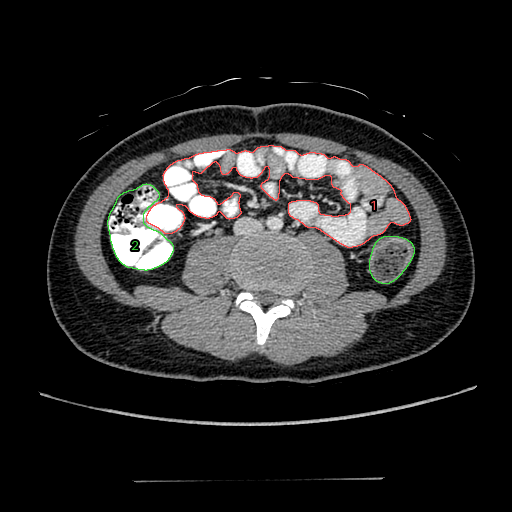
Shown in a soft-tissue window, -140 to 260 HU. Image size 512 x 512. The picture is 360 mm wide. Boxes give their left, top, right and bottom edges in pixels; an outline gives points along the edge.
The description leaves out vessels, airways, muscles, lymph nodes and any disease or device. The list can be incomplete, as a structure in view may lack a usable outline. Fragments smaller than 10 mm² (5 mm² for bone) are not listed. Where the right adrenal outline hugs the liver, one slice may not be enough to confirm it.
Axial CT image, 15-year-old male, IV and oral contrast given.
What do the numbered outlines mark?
1: small intestine
2: large intestine
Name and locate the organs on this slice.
Large intestine: outline (146, 183) (158, 191) (159, 198) (144, 212) (143, 222) (169, 240) (173, 245) (173, 251) (163, 264) (144, 270) (127, 267) (118, 260) (110, 241) (107, 220) (120, 194); left=369, top=236, right=414, bottom=283; about 26.7 cm² on this slice
Small intestine: outline (268, 145) (295, 150) (301, 155) (321, 153) (328, 158) (346, 159) (353, 166) (367, 166) (391, 185) (396, 197) (405, 205) (410, 221) (403, 225) (391, 222) (382, 233) (360, 245) (347, 247) (319, 229) (305, 226) (288, 213) (289, 202) (310, 200) (318, 204) (321, 214) (347, 214) (350, 204) (342, 197) (341, 191) (332, 186) (329, 175) (305, 179) (285, 173) (279, 181) (278, 198) (275, 200) (260, 186) (269, 176) (267, 166) (257, 177) (250, 178) (240, 175) (235, 167) (222, 174) (215, 161) (201, 173) (193, 171) (192, 179) (202, 195) (214, 198) (218, 204) (233, 192) (238, 192) (241, 213) (237, 217) (226, 218) (219, 211) (209, 218) (200, 217) (184, 205) (177, 204) (185, 218) (176, 231) (164, 233) (146, 221) (150, 208) (168, 195) (162, 175) (173, 162) (203, 152) (226, 149) (236, 153) (252, 152) (257, 147); about 61.2 cm² on this slice
Skeleton: outline (243, 292) (249, 293) (251, 295) (252, 300) (265, 313) (272, 308) (282, 304) (286, 300) (290, 300) (293, 303) (292, 307) (286, 315) (278, 317) (273, 322) (267, 337) (263, 343) (259, 343) (257, 340) (256, 324) (251, 314) (243, 310) (236, 301) (238, 296)
Outer skin contour: outline (285, 102) (321, 106) (376, 124) (415, 151) (440, 177) (463, 216) (473, 252) (473, 293) (459, 324) (439, 344) (418, 357) (316, 383) (166, 379) (117, 369) (78, 350) (52, 311) (46, 264) (58, 214) (83, 174) (118, 142) (173, 114) (220, 104) (264, 106)